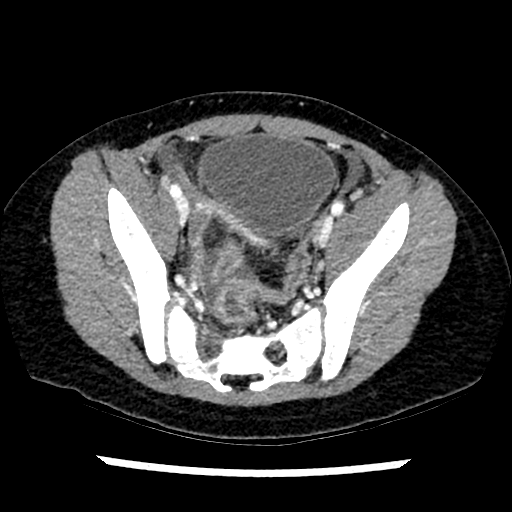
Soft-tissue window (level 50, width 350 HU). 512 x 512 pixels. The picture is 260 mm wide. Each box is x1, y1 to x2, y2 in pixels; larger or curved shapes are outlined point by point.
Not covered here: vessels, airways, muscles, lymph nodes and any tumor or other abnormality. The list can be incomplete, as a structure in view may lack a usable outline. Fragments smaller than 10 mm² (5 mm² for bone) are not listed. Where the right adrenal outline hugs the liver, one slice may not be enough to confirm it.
Axial CT, female aged 10, contrast-enhanced.
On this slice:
| Structure | Location |
|---|---|
| Urinary bladder | outline [255, 133, 279, 134, 312, 144, 328, 155, 335, 168, 333, 185, 316, 212, 300, 226, 284, 233, 270, 235, 248, 226, 212, 196, 202, 179, 200, 161, 210, 146, 227, 138] |
| Small intestine | outline [231, 235, 237, 237, 244, 243, 247, 249, 247, 259, 242, 266, 212, 286, 209, 284, 204, 270, 206, 252, 226, 237] |
| Uterus and cervix | outline [210, 201, 219, 204, 254, 233, 269, 238, 272, 241, 271, 245, 266, 248, 259, 247, 250, 243, 229, 229, 216, 216, 212, 210] |
| Rectum | outline [229, 280, 239, 280, 244, 282, 249, 285, 255, 293, 254, 309, 258, 317, 250, 325, 241, 327, 224, 325, 216, 319, 212, 312, 211, 302, 214, 291, 219, 285] |
| Large intestine | outline [301, 241, 306, 241, 309, 245, 310, 265, 307, 277, 289, 303, 285, 305, 270, 303, 262, 298, 258, 292, 246, 282, 246, 280, 250, 276, 255, 276, 270, 288, 279, 290, 282, 286, 286, 258, 290, 250] |
| Bones | outline [111, 188, 115, 188, 126, 199, 166, 269, 170, 297, 164, 305, 163, 341, 166, 358, 159, 363, 152, 361, 146, 352, 133, 281, 111, 234, 107, 201]; outline [180, 304, 193, 323, 195, 349, 201, 361, 217, 358, 226, 340, 244, 336, 274, 336, 314, 308, 320, 313, 319, 353, 298, 381, 280, 381, 258, 391, 252, 390, 250, 384, 261, 381, 264, 378, 261, 373, 223, 373, 219, 380, 231, 389, 218, 391, 207, 381, 183, 375, 177, 367, 179, 363, 170, 354, 167, 343, 169, 314] with a hole [277, 339, 288, 351, 288, 360, 278, 367, 262, 355, 263, 349]; outline [403, 203, 407, 204, 409, 210, 404, 240, 368, 286, 340, 368, 334, 376, 324, 379, 322, 358, 326, 343, 326, 306, 323, 300, 333, 282, 364, 252, 394, 210] |
| Skin surface | outline [220, 91, 284, 92, 335, 104, 423, 152, 471, 198, 489, 222, 510, 261, 510, 300, 489, 358, 470, 386, 393, 417, 342, 431, 291, 439, 233, 440, 181, 433, 125, 415, 48, 385, 29, 371, 1, 300, 1, 212, 10, 198, 45, 161, 94, 128, 174, 100] |